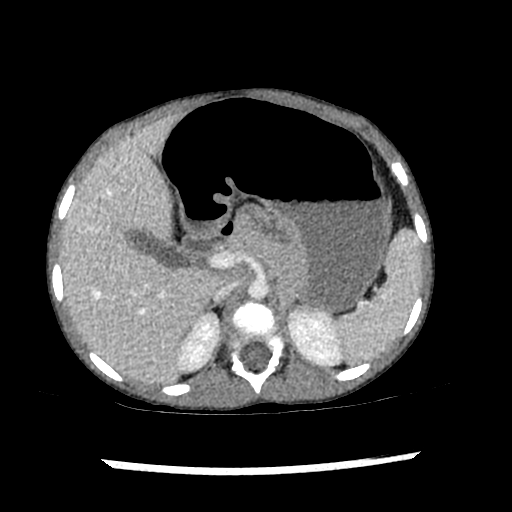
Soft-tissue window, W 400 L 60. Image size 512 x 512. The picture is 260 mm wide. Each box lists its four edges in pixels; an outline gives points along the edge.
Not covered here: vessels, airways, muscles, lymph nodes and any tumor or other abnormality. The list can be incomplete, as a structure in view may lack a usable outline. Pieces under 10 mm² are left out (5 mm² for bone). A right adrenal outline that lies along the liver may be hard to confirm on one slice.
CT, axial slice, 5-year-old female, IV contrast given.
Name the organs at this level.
Liver, gallbladder, stomach, right kidney, duodenum, pancreas, small intestine, spinal canal, left kidney and spleen.
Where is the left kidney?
At left=286, top=308, right=342, bottom=365.
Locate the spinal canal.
At left=241, top=342, right=269, bottom=368.
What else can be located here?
- Liver: outline (177, 112) (182, 113) (167, 130) (154, 158) (171, 196) (171, 234) (168, 238) (144, 227) (129, 226) (121, 238) (130, 251) (158, 261) (171, 272) (199, 268) (231, 276) (234, 281) (218, 289) (186, 330) (175, 353) (179, 378) (175, 383) (166, 384) (124, 375) (80, 335) (65, 300) (61, 232) (92, 164) (131, 133)
- Gallbladder: outline (130, 228) (141, 228) (173, 244) (180, 250) (188, 261) (189, 265) (181, 269) (172, 270) (154, 257) (133, 251) (126, 244) (123, 238) (125, 231)
- Stomach: outline (240, 95) (272, 100) (327, 118) (352, 131) (368, 147) (385, 197) (388, 228) (373, 280) (347, 309) (320, 310) (306, 301) (310, 281) (306, 257) (292, 228) (263, 202) (235, 194) (218, 231) (207, 237) (198, 237) (186, 228) (178, 192) (162, 164) (162, 150) (176, 124) (191, 110) (207, 102)
- Right kidney: left=177, top=312, right=220, bottom=373
- Duodenum: outline (229, 219) (233, 221) (234, 227) (232, 233) (224, 241) (222, 247) (209, 256) (207, 265) (205, 267) (200, 267) (194, 264) (183, 252) (180, 246) (180, 241) (186, 237) (191, 237) (199, 240) (207, 240) (213, 238) (220, 232)
- Pancreas: outline (240, 214) (246, 214) (251, 218) (252, 226) (257, 232) (293, 247) (303, 258) (306, 270) (304, 289) (300, 296) (284, 310) (279, 309) (274, 301) (268, 275) (262, 263) (245, 251) (224, 249) (226, 242) (235, 233) (235, 218)
- Small intestine: outline (246, 203) (252, 203) (260, 206) (282, 222) (290, 230) (295, 241) (295, 245) (288, 242) (279, 241) (268, 234) (258, 230) (255, 227) (253, 217) (249, 213) (244, 211) (236, 212) (235, 209) (238, 206)
- Spleen: outline (403, 228) (415, 233) (421, 251) (418, 288) (403, 329) (394, 342) (377, 357) (360, 363) (348, 363) (337, 324) (345, 316) (365, 308) (384, 287) (386, 256)
- Bones: left=52, top=266, right=63, bottom=298; left=58, top=187, right=74, bottom=217; left=90, top=354, right=120, bottom=380; left=164, top=384, right=188, bottom=395; outline (248, 303) (260, 304) (271, 312) (273, 317) (273, 327) (269, 334) (277, 337) (282, 343) (281, 353) (277, 364) (264, 380) (258, 391) (233, 369) (233, 356) (236, 356) (246, 371) (253, 374) (259, 374) (265, 370) (272, 356) (272, 348) (267, 335) (246, 332) (234, 322) (233, 318) (236, 311); left=338, top=364, right=367, bottom=379; left=392, top=163, right=407, bottom=184; left=405, top=300, right=421, bottom=331; left=414, top=216, right=426, bottom=240
- Skin surface: outline (245, 89) (294, 92) (344, 108) (375, 125) (397, 148) (415, 178) (433, 237) (433, 289) (425, 320) (410, 346) (388, 369) (355, 392) (332, 401) (304, 405) (256, 405) (215, 412) (192, 412) (138, 401) (115, 390) (92, 373) (74, 353) (60, 329) (46, 279) (46, 245) (56, 198) (85, 150) (114, 124) (170, 100)